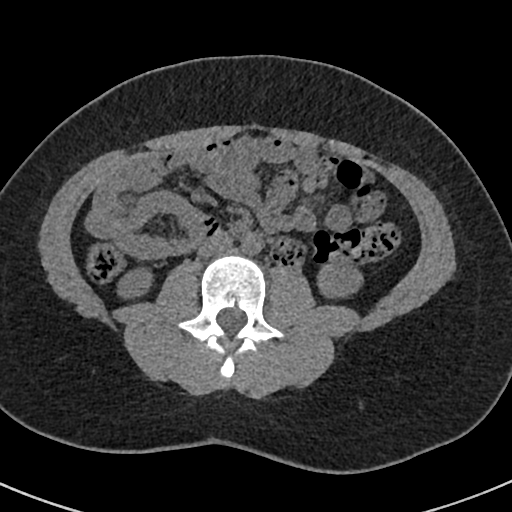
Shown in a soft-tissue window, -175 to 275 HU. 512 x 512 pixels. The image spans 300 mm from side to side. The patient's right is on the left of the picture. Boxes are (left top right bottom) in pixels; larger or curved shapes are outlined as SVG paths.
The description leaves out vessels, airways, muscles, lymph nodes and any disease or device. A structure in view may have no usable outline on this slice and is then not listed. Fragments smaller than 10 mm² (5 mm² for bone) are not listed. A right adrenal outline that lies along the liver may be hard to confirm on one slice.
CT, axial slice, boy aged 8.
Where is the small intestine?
Outline M247 134L277 136L361 164L377 178L385 194L387 206L384 213L346 229L317 227L310 231L276 232L246 229L227 249L213 251L203 245L193 252L159 260L133 257L112 241L97 237L86 228L84 217L92 206L95 187L130 156L140 152L199 146Z.
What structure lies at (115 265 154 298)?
Right kidney.
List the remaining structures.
Large intestine: (86 241 127 286); outline M390 220L398 225L402 238L398 247L380 261L355 264L341 260H327L317 264L308 262L297 268H289L275 264L270 257L272 243L281 234L306 237L318 230L344 232L353 227L362 229L377 222Z
Left kidney: (317 263 363 298)
Bones: outline M227 256L249 260L260 270L265 285L263 319L282 334L265 340H253L254 350L239 351L245 339L238 337V334L247 323L248 317L235 302L232 306L220 309L215 316L216 323L223 332L216 337V343L222 348V352L210 347L206 338L201 340L179 325L199 315L203 304L201 284L204 272L216 260Z; (221 357 234 377)
Skin surface: outline M247 54L289 56L338 66L410 103L464 155L510 230V385L486 416L458 439L383 469L329 474L300 469L221 445L151 453L91 451L44 437L1 412V185L62 121L115 85L149 70L186 60Z